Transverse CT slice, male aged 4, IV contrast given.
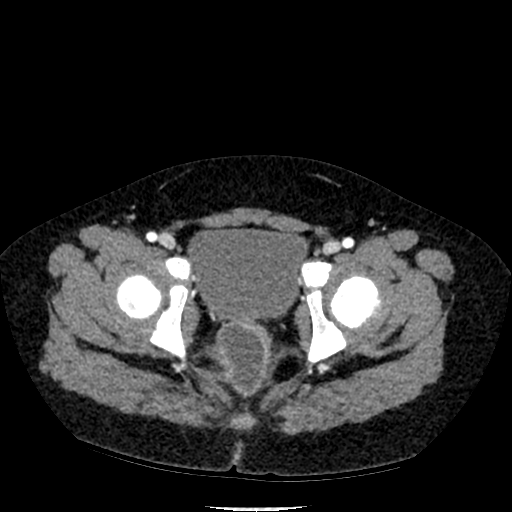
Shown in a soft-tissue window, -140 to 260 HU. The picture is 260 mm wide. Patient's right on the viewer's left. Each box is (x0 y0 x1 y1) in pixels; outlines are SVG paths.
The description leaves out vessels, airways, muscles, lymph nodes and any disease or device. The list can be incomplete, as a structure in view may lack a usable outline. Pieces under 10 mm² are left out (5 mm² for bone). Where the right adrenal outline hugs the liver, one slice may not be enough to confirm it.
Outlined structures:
[{"structure": "right femoral head", "location": ["(117 275 160 318)"]},
{"structure": "urinary bladder", "location": ["outline M220 229L263 230L292 234L305 240L306 252L297 273L296 294L284 314L221 318L210 310L197 286L189 244L200 232Z"]},
{"structure": "rectum", "location": ["outline M240 318L259 323L267 332L270 340L265 377L258 389L250 395H244L237 391L228 380L216 347V336L220 328L231 320Z"]},
{"structure": "left femoral head", "location": ["(331 277 379 327)"]},
{"structure": "other bones", "location": ["outline M175 285H182L187 290V297L183 305L180 318V331L184 346V354L182 357L150 341L152 333L156 329L157 321L162 313L170 306L171 299L169 292L170 289Z", "(166 258 189 279)", "(302 261 331 287)", "outline M315 290H319L321 293V306L324 317L328 321L332 322L341 332L346 344L343 348L327 357L313 362L308 359L313 334V325L306 297Z"]},
{"structure": "skin surface", "location": ["outline M240 155L305 157L355 172L473 232L510 267V299L478 380L446 425L410 457L371 469L300 477L201 471L161 465L84 441L64 424L34 382L1 300V249L39 224L159 170L195 160Z"]}]